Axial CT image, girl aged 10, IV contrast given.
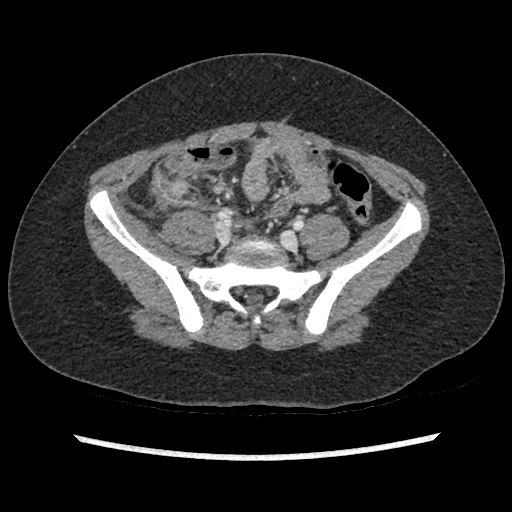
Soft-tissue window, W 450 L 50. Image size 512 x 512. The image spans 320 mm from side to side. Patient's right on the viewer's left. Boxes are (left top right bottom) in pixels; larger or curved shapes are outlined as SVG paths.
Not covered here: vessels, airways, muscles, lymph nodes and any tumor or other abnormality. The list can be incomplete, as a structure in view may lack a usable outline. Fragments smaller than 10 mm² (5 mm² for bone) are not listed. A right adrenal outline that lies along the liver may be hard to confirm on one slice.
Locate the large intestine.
Outline M208 144H225L232 146L237 154L235 162L226 169H211L188 176L176 175L165 167L164 157L167 154Z; outline M330 157L351 162L369 178L372 184V213L368 225L363 226L358 223L349 212L346 203L333 190L326 169L327 160Z; 15.0 cm².
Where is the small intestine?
Outline M258 135L274 137L324 153L325 176L332 195L320 204H296L282 217H263V213L294 186V174L283 156H271L264 165L269 183L268 193L259 201H252L245 195L241 178L248 161L247 145Z; 17.4 cm².
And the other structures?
Bones: outline M101 191L106 192L111 206L127 232L151 254L175 266L199 308L202 325L198 330L192 332L185 328L179 318L175 300L159 274L116 238L98 218L90 206V201Z; outline M230 262L256 269L281 266L287 271L296 273L314 270L320 275V280L312 284L296 299L282 298L273 309L267 312L264 309L280 292L277 286L270 284L233 285L228 289V292L245 310L243 312L234 308L226 300L217 301L207 297L199 284L189 277V272L195 267L215 268Z; (249 242 272 249); outline M408 202L420 213L421 227L354 274L336 296L330 308L324 330L317 334L310 332L306 327L305 321L314 302L327 285L332 271L361 257L377 245L395 225Z
Skin surface: outline M253 52L302 56L346 70L401 104L443 144L475 188L499 239L504 286L492 324L471 347L425 371L398 392L374 401L330 409L169 405L87 385L52 370L23 342L12 320L8 301V274L14 239L26 206L40 182L67 146L89 124L136 88L192 62Z